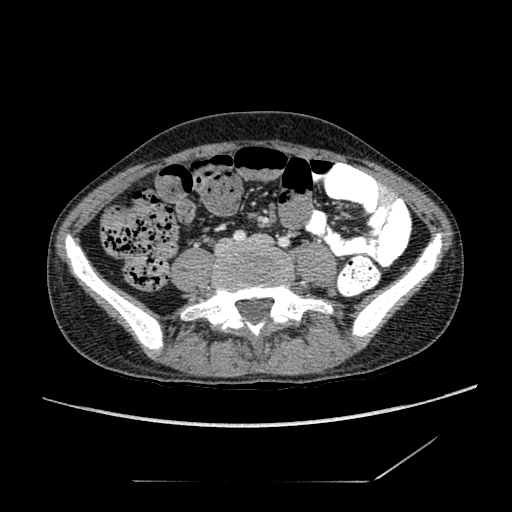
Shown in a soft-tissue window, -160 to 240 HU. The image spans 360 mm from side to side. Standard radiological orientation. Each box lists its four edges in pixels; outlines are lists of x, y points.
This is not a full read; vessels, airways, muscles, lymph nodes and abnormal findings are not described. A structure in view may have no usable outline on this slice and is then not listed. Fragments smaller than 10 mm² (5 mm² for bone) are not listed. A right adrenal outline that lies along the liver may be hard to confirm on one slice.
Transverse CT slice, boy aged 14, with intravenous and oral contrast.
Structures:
Large intestine at outline (140, 188) (153, 188) (164, 202) (170, 203) (178, 224) (177, 253) (165, 261) (169, 268) (168, 278) (159, 289) (151, 292) (136, 289) (125, 281) (122, 275) (123, 259) (108, 255) (99, 238) (103, 210) (126, 200); left=336, top=255, right=381, bottom=297. The small intestine is at outline (248, 145) (272, 147) (310, 159) (343, 162) (383, 183) (404, 201) (411, 216) (411, 232) (401, 254) (384, 267) (366, 253) (336, 257) (315, 235) (306, 230) (284, 227) (277, 210) (280, 185) (276, 180) (244, 180) (239, 208) (229, 216) (210, 213) (198, 193) (190, 191) (185, 196) (197, 210) (193, 223) (186, 227) (180, 221) (174, 204) (158, 193) (154, 184) (157, 171) (170, 164) (222, 154). The bones are at outline (68, 236) (80, 249) (92, 271) (101, 281) (119, 296) (156, 321) (161, 333) (161, 345) (159, 347) (150, 348) (145, 345) (125, 318) (105, 298) (75, 273) (66, 250) (66, 238); outline (278, 286) (283, 286) (300, 298) (321, 300) (331, 306) (331, 312) (308, 310) (298, 320) (288, 318) (284, 322) (279, 322) (275, 321) (270, 315) (274, 299) (270, 296) (253, 296) (244, 297) (234, 302) (243, 324) (238, 328) (229, 326) (223, 328) (221, 323) (213, 324) (206, 318) (185, 319) (181, 316) (185, 306) (200, 300) (205, 302) (214, 296) (219, 289) (234, 293) (246, 288); left=247, top=323, right=263, bottom=334; outline (437, 234) (440, 235) (441, 246) (435, 257) (433, 268) (393, 304) (374, 328) (364, 335) (355, 334) (353, 332) (354, 323) (359, 314) (380, 294) (395, 285) (411, 270). Skin surface: outline (260, 110) (305, 114) (335, 124) (412, 174) (443, 201) (455, 220) (463, 250) (461, 292) (444, 331) (422, 352) (388, 367) (311, 383) (188, 385) (147, 381) (115, 373) (86, 359) (61, 332) (48, 295) (48, 244) (63, 209) (89, 183) (159, 133) (204, 116).